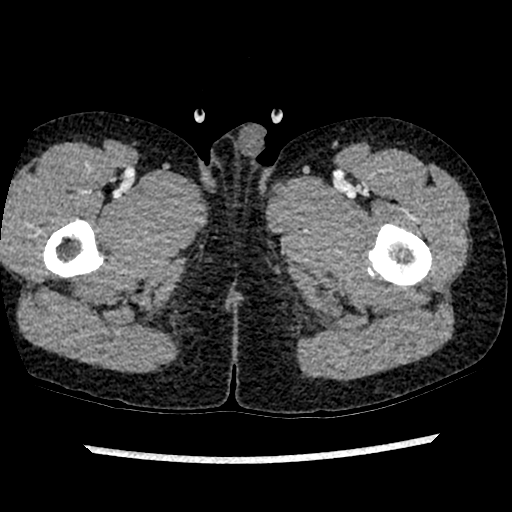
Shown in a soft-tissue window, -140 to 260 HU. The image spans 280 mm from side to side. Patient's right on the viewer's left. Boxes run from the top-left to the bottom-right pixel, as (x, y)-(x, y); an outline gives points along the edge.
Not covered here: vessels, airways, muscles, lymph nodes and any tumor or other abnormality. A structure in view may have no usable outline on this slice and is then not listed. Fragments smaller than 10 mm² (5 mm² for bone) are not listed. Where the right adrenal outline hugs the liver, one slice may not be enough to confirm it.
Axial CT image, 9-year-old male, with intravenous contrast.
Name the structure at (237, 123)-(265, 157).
Gonad.
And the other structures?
- Bone: outline (76, 219) (83, 220) (90, 225) (94, 232) (96, 249) (103, 258) (103, 262) (88, 273) (65, 277) (54, 273) (46, 267) (43, 260) (43, 252) (50, 236) (56, 230); outline (385, 224) (391, 224) (411, 232) (428, 247) (432, 257) (431, 265) (427, 273) (419, 281) (405, 286) (395, 284) (382, 277) (372, 266) (368, 253) (374, 247) (378, 232)
- Body surface (skin): outline (95, 111) (114, 112) (151, 122) (178, 135) (199, 151) (207, 150) (224, 134) (246, 121) (258, 122) (267, 129) (265, 146) (270, 155) (301, 134) (353, 118) (395, 118) (431, 132) (456, 151) (474, 172) (499, 226) (510, 271) (510, 294) (494, 342) (471, 367) (437, 383) (390, 401) (336, 412) (275, 414) (251, 410) (235, 403) (200, 410) (149, 409) (71, 391) (36, 377) (18, 349) (1, 298) (1, 210) (18, 162) (35, 130) (55, 118)